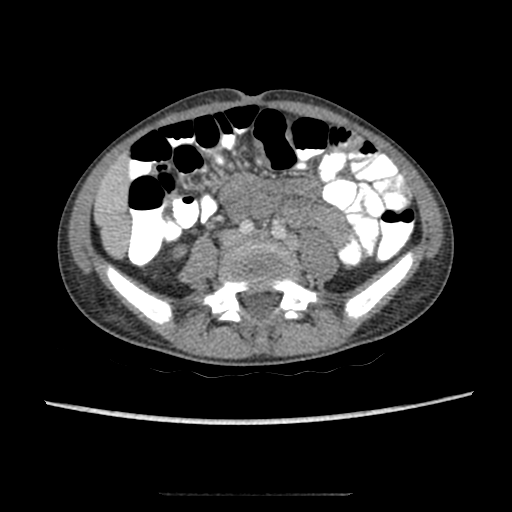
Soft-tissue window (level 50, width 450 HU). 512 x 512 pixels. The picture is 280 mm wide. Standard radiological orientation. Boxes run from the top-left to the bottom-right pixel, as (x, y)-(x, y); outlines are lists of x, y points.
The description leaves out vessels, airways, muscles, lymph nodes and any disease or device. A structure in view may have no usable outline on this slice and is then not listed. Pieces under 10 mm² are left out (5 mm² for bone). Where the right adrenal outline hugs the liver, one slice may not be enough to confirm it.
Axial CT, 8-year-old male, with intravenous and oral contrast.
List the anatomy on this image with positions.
[{"structure": "liver", "location": ["outline (123, 155) (127, 157) (130, 178) (127, 208) (131, 227) (129, 244) (125, 254) (122, 257) (114, 258) (108, 253) (102, 241) (101, 229) (94, 219) (94, 204) (98, 188) (107, 170) (113, 161)"], "area": "about 8.4 cm² on this slice"},
{"structure": "small intestine", "location": ["outline (359, 136) (368, 139) (392, 162) (413, 196) (408, 206) (383, 211) (377, 244) (365, 261) (349, 266) (343, 264) (321, 230) (313, 226) (293, 227) (280, 214) (260, 219) (216, 215) (205, 222) (200, 220) (199, 201) (209, 188) (210, 176) (217, 168) (244, 156) (260, 172) (286, 176) (334, 150) (350, 146)"], "area": "about 41.6 cm² on this slice"},
{"structure": "large intestine", "location": ["outline (245, 104) (261, 104) (290, 114) (319, 118) (350, 129) (353, 135) (344, 146) (326, 151) (305, 167) (290, 171) (263, 169) (243, 153) (236, 153) (218, 163) (205, 177) (195, 204) (194, 223) (147, 261) (134, 263) (130, 258) (133, 144) (157, 128)", "outline (409, 208) (413, 210) (415, 217) (413, 227) (409, 235) (389, 259) (380, 261) (377, 258) (377, 253) (382, 241) (381, 222) (384, 213) (387, 210) (401, 211)"], "area": "about 50.6 cm² on this slice"},
{"structure": "right kidney", "location": ["(172, 244)-(186, 257)"]},
{"structure": "skeleton", "location": ["outline (109, 268) (115, 270) (147, 294) (165, 302) (170, 309) (170, 315) (168, 319) (161, 323) (157, 322) (146, 316) (128, 301) (110, 281) (108, 277)", "outline (226, 282) (242, 282) (244, 283) (246, 288) (235, 293) (235, 298) (238, 303) (238, 309) (236, 310) (236, 312) (239, 316) (239, 319) (237, 321) (221, 319) (220, 317) (224, 312) (213, 312) (211, 306) (204, 302) (206, 297) (212, 296) (222, 288)", "outline (286, 279) (305, 290) (313, 292) (315, 294) (315, 301) (310, 301) (307, 303) (304, 309) (295, 311) (297, 315) (296, 317) (285, 316) (288, 310) (280, 306) (284, 292) (274, 287) (278, 281) (281, 282)", "outline (407, 254) (410, 255) (412, 262) (404, 277) (386, 292) (368, 311) (357, 317) (349, 315) (346, 310) (347, 303) (378, 280)"]},
{"structure": "outer skin contour", "location": ["outline (215, 89) (234, 90) (250, 96) (274, 90) (295, 90) (318, 96) (362, 118) (417, 162) (443, 199) (453, 232) (453, 257) (447, 280) (435, 301) (420, 316) (386, 337) (326, 357) (283, 365) (227, 367) (188, 361) (134, 345) (101, 329) (81, 312) (64, 285) (58, 262) (60, 219) (74, 186) (94, 159) (117, 138) (170, 104)"]}]